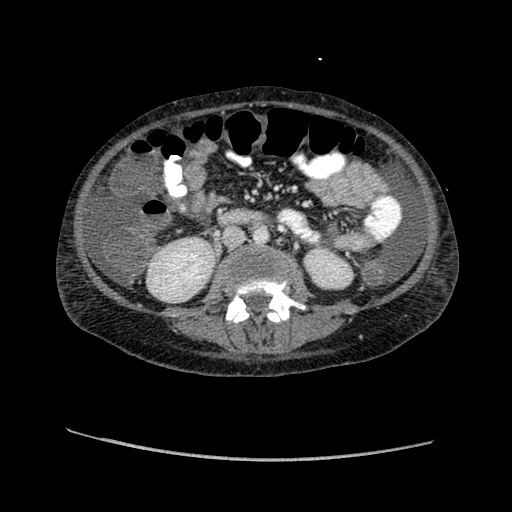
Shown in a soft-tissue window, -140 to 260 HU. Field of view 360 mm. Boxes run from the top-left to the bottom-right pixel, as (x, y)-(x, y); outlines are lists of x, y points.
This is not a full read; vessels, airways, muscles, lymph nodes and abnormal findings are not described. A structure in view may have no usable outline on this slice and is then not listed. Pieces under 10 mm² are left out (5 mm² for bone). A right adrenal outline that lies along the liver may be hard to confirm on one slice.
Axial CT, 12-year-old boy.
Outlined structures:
Duodenum: (217, 208)-(271, 225)
Small intestine: outline (184, 126) (217, 146) (203, 164) (205, 170) (203, 191) (206, 194) (215, 191) (231, 200) (228, 204) (216, 206) (207, 224) (173, 212) (164, 196) (160, 148) (173, 129); outline (226, 149) (229, 149) (238, 156) (249, 156) (251, 158) (250, 164) (246, 168) (238, 166) (226, 157) (224, 154); outline (300, 151) (308, 159) (337, 153) (373, 166) (401, 206) (401, 220) (395, 230) (380, 243) (361, 251) (341, 251) (299, 240) (276, 219) (281, 209) (292, 208) (302, 212) (307, 225) (315, 232) (334, 225) (340, 234) (357, 230) (366, 215) (364, 210) (344, 205) (326, 207) (305, 185) (306, 175) (290, 160)
Large intestine: outline (158, 127) (167, 130) (167, 136) (157, 150) (159, 186) (172, 222) (158, 234) (158, 246) (143, 271) (134, 278) (128, 278) (108, 264) (102, 244) (112, 232) (133, 221) (142, 198) (138, 195) (114, 195) (108, 179) (126, 153) (128, 145) (136, 137) (143, 137); outline (270, 107) (302, 110) (344, 122) (366, 138) (367, 147) (358, 156) (337, 151) (316, 155) (304, 148) (284, 159) (241, 155) (222, 141) (201, 137) (192, 128) (193, 120) (204, 115); (361, 258)-(387, 287)
Right kidney: outline (187, 236) (203, 238) (209, 243) (215, 256) (213, 270) (203, 287) (188, 300) (180, 303) (161, 301) (155, 298) (146, 286) (145, 277) (148, 265) (153, 255) (162, 246)
Left kidney: (303, 247)-(354, 290)
Bones: (226, 298)-(248, 321); outline (269, 282) (275, 284) (283, 284) (281, 290) (282, 293) (286, 297) (303, 307) (291, 305) (288, 308) (289, 315) (286, 319) (279, 321) (271, 320) (268, 317) (268, 315) (273, 310) (270, 307) (270, 301) (272, 299) (272, 296) (263, 287) (265, 283)
Skin surface: outline (247, 86) (278, 86) (320, 92) (363, 108) (400, 132) (419, 152) (437, 179) (457, 242) (457, 279) (445, 308) (435, 321) (396, 349) (366, 361) (301, 373) (271, 377) (201, 375) (169, 369) (134, 357) (81, 329) (66, 313) (56, 283) (58, 238) (70, 192) (88, 161) (122, 128) (158, 106) (189, 96)